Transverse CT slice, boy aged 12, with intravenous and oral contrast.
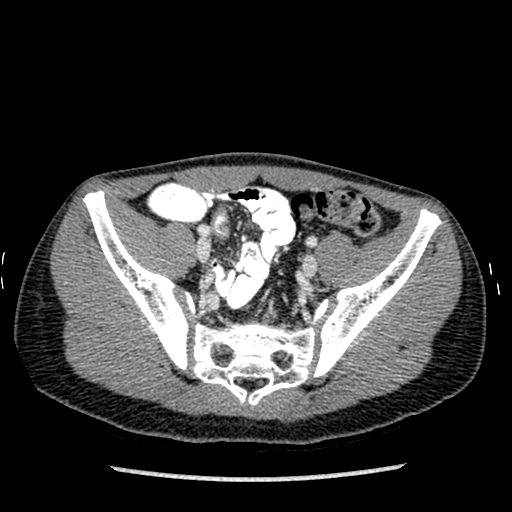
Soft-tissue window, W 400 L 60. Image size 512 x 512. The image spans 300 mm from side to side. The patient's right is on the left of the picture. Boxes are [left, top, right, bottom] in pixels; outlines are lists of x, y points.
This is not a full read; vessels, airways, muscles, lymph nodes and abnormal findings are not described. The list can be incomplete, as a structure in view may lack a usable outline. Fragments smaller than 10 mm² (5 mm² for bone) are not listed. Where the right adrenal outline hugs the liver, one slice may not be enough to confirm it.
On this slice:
| Label | Position |
|---|---|
| Large intestine | outline 166,181 182,184 196,191 203,197 206,204 206,212 200,221 172,221 154,214 148,208 146,202 148,194 154,188; outline 332,189 349,189 368,198 372,207 381,216 379,229 371,235 361,237 356,235 353,229 325,221 317,215 308,223 304,223 292,212 290,201 295,194 299,192 313,194 317,191 |
| Small intestine | outline 249,186 268,187 282,194 289,202 296,230 293,239 273,257 267,277 253,297 243,307 231,309 216,289 215,271 210,262 218,258 226,268 231,268 240,257 243,242 259,241 262,232 243,204 217,201 208,207 201,192 214,194; outline 220,204 224,205 227,208 230,221 230,232 229,237 226,241 218,241 214,239 210,231 210,220 212,214 216,207 |
| Bones | outline 98,191 104,193 112,225 127,252 142,267 165,276 174,285 173,296 188,326 185,352 187,365 184,369 169,356 104,255 83,200 87,194; [185, 292, 194, 313]; outline 197,324 219,332 229,331 235,325 249,324 280,329 288,334 312,328 313,353 306,366 307,378 292,387 276,389 251,404 248,401 250,395 270,380 261,375 237,375 232,382 246,392 245,400 241,402 224,385 205,382 194,372; [313, 299, 328, 322]; outline 422,209 435,214 441,223 430,236 412,272 335,363 324,374 315,377 322,347 322,328 338,304 338,292 368,282 382,272 409,240 |
| Skin surface | outline 223,152 271,152 307,158 413,188 440,201 465,233 485,283 485,346 479,368 470,383 440,405 392,425 352,437 301,446 190,444 136,435 69,409 44,394 32,379 16,344 14,317 30,257 59,207 78,185 96,174 |